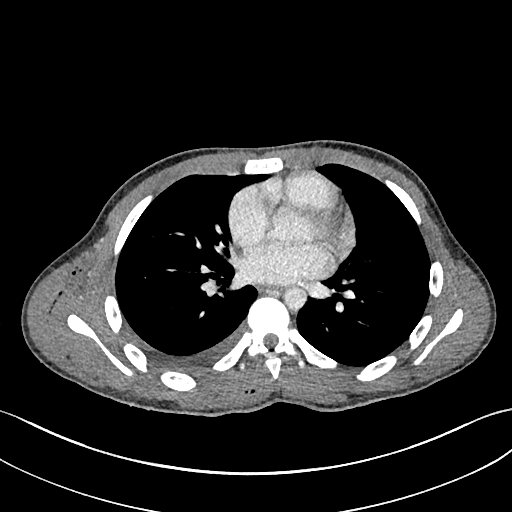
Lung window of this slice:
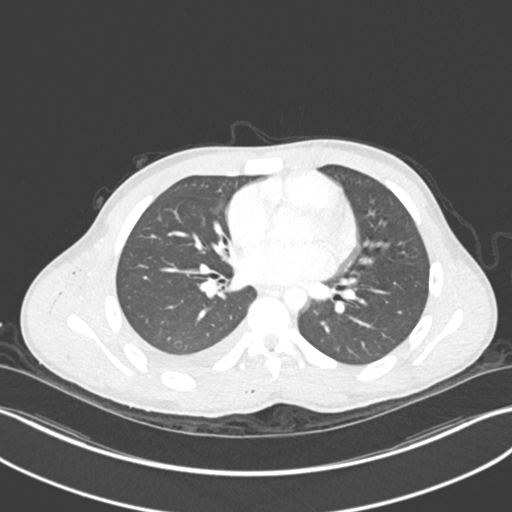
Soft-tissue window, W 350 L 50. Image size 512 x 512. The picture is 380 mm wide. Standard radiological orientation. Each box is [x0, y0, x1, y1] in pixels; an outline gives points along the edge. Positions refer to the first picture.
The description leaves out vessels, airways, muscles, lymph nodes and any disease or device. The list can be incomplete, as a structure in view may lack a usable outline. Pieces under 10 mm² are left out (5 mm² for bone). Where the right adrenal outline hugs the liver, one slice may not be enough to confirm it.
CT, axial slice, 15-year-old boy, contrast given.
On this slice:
The spinal canal is at [263, 333, 277, 347]. The right lung is at outline 195,175 260,177 232,195 225,211 230,236 226,241 222,240 224,233 220,225 213,224 219,236 213,248 233,269 233,276 227,285 211,277 199,285 209,298 214,295 224,298 225,292 245,286 252,286 257,294 245,316 230,333 204,349 177,355 151,345 128,322 116,294 116,269 122,249 144,211 175,182 with a hole 172,231 182,231 185,235 169,236 with a hole 194,235 202,244 200,250 195,246 with a hole 201,263 213,271 209,274 194,274 194,271 199,270 with a hole 166,267 174,267 178,271 166,272 with a hole 203,309 206,312 202,318 198,319 197,316; 91.7 cm². Left lung: outline 326,164 352,168 388,188 413,219 429,259 429,292 419,320 396,347 364,365 337,361 317,349 298,330 298,313 310,300 325,300 335,294 346,300 356,299 356,294 349,287 356,280 353,277 340,280 344,286 341,291 325,283 358,244 354,214 342,188 319,170 with a hole 337,301 344,302 344,310 340,314 335,310; 83.4 cm². The heart is at outline 296,171 315,172 338,189 351,215 353,245 335,270 322,279 271,280 252,272 240,259 230,230 229,210 233,199 242,190; 61.4 cm². The esophagus is at [260, 284, 284, 293]. Bones at outline 72,314 82,320 93,331 104,347 131,371 130,375 125,374 117,367 93,338 74,331 68,325 68,317; [105, 296, 121, 332]; outline 148,196 151,197 148,204 137,218 123,244 116,253 114,251 115,242 125,219 133,208; [124, 344, 146, 371]; [161, 371, 195, 391]; outline 266,297 276,299 285,307 289,319 287,328 296,330 311,346 332,359 335,362 333,367 320,367 310,362 300,347 289,338 288,341 292,345 294,353 277,352 275,347 278,343 278,337 269,332 262,340 267,349 266,352 257,352 251,355 248,351 248,345 233,365 224,370 214,368 214,365 232,350 246,332 252,332 253,330 248,323 250,309 257,300; [240, 364, 243, 369]; [245, 157, 282, 173]; [266, 357, 280, 378]; [299, 361, 303, 365]; outline 388,356 393,356 395,358 395,362 391,368 385,373 368,381 361,380 357,377 368,365; outline 386,181 392,182 400,187 411,198 417,208 420,217 419,222 414,218 401,200 387,185; outline 425,316 429,316 431,318 430,327 420,343 416,347 412,348 410,342 410,335; outline 459,309 462,312 462,316 461,322 456,329 440,338 425,357 419,363 415,363 414,362 423,352 426,346 439,335 455,312; [430, 262, 443, 295]. Skin surface at outline 312,140 351,142 389,154 411,169 426,186 450,231 480,269 493,295 493,332 486,346 468,365 413,393 338,411 321,411 295,403 273,403 242,413 191,415 144,409 110,399 59,375 32,352 22,330 22,309 28,291 41,272 88,231 108,200 132,176 163,158 187,150 262,148.